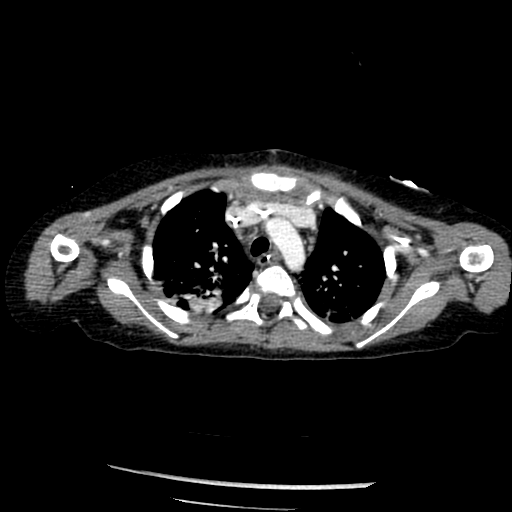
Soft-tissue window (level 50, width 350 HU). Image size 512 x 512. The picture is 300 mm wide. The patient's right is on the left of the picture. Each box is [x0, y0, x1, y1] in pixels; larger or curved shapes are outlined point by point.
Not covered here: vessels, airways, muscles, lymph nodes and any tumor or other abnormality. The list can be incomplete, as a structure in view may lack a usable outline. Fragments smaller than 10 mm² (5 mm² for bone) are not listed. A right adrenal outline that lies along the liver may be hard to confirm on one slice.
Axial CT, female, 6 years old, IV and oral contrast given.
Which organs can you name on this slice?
Vertebral canal, right lung, left lung and esophagus.
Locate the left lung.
Outline 327,208 367,232 379,246 384,264 385,276 375,301 362,314 344,322 334,321 314,311 302,291 301,274.
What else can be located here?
Vertebral canal: [259, 293, 280, 312]
Right lung: outline 203,189 225,196 225,222 253,264 248,284 227,304 216,290 168,295 154,273 152,243 158,224 184,198
Esophagus: [257, 250, 277, 265]
Bone: [50, 234, 79, 261]; outline 111,278 121,280 124,282 140,306 157,322 177,336 172,337 158,327 130,298 121,293 115,293 112,291 108,285 108,280; [142, 246, 153, 277]; outline 159,301 163,301 171,306 179,308 184,311 187,314 187,321 184,323 180,323 172,319 160,307 158,303; [161, 192, 182, 212]; outline 253,294 257,294 259,296 256,311 261,320 261,323 258,324 253,320 245,318 229,319 229,315 241,310 250,302 250,298; [237, 288, 249, 303]; [253, 173, 294, 190]; [257, 268, 294, 295]; [279, 302, 292, 317]; outline 297,298 299,298 303,306 310,313 330,329 329,333 323,334 317,331 297,311 294,306 294,302; [295, 319, 305, 329]; [306, 191, 319, 204]; outline 340,198 357,215 359,219 359,224 352,222 342,213 338,212 335,209 336,202; outline 430,282 436,282 439,286 437,291 433,295 421,299 413,304 385,331 363,345 359,347 357,345 390,323 406,307 414,292 423,284; [362, 303, 381, 324]; [384, 247, 395, 277]; [460, 245, 493, 272]
Body surface (skin): outline 268,148 289,150 400,178 460,202 509,228 510,300 499,326 490,333 468,335 434,351 407,352 373,359 271,361 245,356 206,357 151,350 131,351 97,341 70,325 40,333 30,331 11,315 1,295 1,277 24,233 55,206 111,172 154,156 174,152 242,153